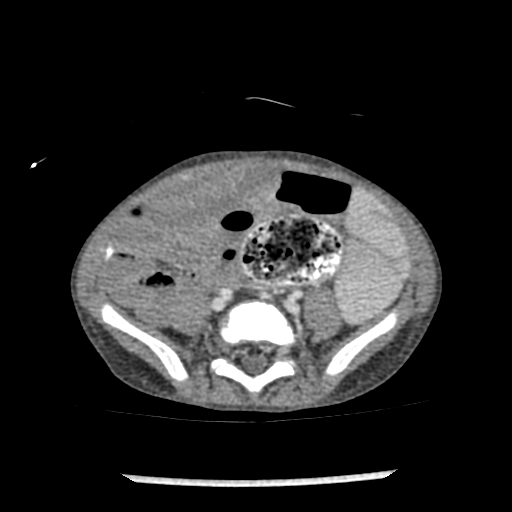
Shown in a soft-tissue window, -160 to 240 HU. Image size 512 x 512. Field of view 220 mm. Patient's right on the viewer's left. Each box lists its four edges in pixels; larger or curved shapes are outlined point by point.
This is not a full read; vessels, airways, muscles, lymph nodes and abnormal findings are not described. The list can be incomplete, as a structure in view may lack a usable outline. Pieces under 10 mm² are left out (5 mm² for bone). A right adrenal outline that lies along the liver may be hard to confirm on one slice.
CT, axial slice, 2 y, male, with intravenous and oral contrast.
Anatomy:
The small intestine is at outline (270, 160) (292, 162) (343, 178) (369, 193) (396, 217) (409, 243) (411, 267) (403, 291) (390, 308) (361, 324) (348, 324) (338, 310) (333, 292) (333, 281) (346, 251) (346, 239) (332, 222) (306, 211) (288, 211) (264, 217) (245, 231) (237, 248) (236, 264) (250, 283) (249, 287) (210, 286) (186, 291) (169, 304) (165, 320) (160, 325) (140, 319) (103, 290) (99, 282) (100, 272) (116, 251) (109, 241) (109, 234) (136, 203) (155, 190) (198, 172). Large intestine: left=104, top=243, right=114, bottom=262; outline (291, 213) (315, 216) (340, 233) (343, 251) (336, 272) (328, 280) (314, 285) (274, 286) (251, 280) (239, 264) (240, 246) (245, 235) (269, 218). Bones at outline (106, 305) (110, 306) (128, 323) (170, 348) (181, 363) (186, 377) (181, 380) (173, 377) (169, 373) (159, 356) (145, 342) (126, 331) (106, 322) (102, 316) (102, 309); outline (217, 359) (224, 360) (228, 364) (232, 365) (250, 378) (255, 378) (263, 374) (278, 361) (291, 362) (292, 363) (290, 365) (292, 367) (293, 373) (276, 377) (264, 384) (259, 390) (251, 391) (241, 382) (226, 375) (216, 373) (215, 369) (212, 367) (212, 362); left=222, top=302, right=293, bottom=344; outline (392, 313) (395, 315) (395, 322) (392, 327) (370, 340) (353, 356) (342, 370) (333, 374) (327, 372) (328, 366) (334, 356) (343, 347) (377, 325). Skin surface: outline (220, 150) (279, 150) (330, 162) (386, 190) (413, 213) (429, 235) (441, 270) (437, 308) (407, 360) (374, 389) (343, 403) (291, 413) (211, 411) (155, 397) (131, 387) (112, 372) (90, 342) (78, 318) (71, 287) (74, 263) (90, 233) (113, 208) (162, 170) (192, 156).